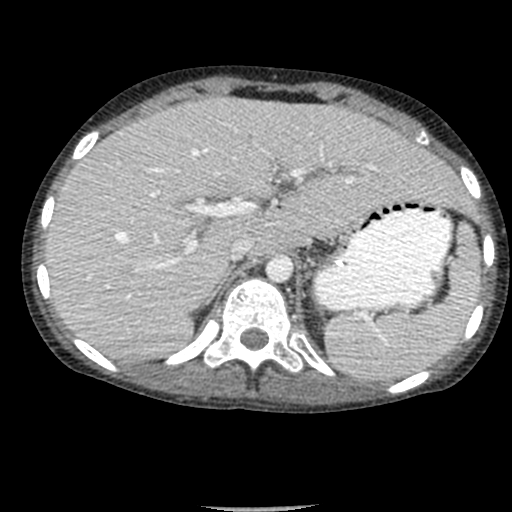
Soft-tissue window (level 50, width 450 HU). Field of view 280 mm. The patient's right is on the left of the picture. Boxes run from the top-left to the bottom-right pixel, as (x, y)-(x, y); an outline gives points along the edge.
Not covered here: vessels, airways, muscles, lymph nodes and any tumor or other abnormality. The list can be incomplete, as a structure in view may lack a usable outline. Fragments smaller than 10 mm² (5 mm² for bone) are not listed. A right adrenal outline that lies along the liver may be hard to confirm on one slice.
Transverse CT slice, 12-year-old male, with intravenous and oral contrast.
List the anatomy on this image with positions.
| Structure | Location |
|---|---|
| Spinal canal | (240, 328)-(267, 349) |
| Liver | outline (211, 97) (328, 105) (374, 118) (398, 130) (448, 165) (467, 189) (477, 209) (478, 220) (459, 209) (427, 200) (403, 199) (384, 203) (332, 238) (275, 247) (236, 262) (193, 313) (193, 334) (179, 349) (151, 360) (126, 362) (112, 359) (69, 327) (54, 300) (47, 244) (60, 190) (76, 163) (117, 130) (160, 108) |
| Spleen | outline (462, 221) (469, 223) (475, 232) (481, 269) (475, 305) (454, 344) (429, 365) (381, 382) (355, 379) (334, 367) (326, 355) (324, 344) (326, 325) (332, 316) (417, 313) (444, 299) (450, 287) (449, 264) (455, 251) (456, 230) |
| Stomach | outline (400, 201) (436, 205) (448, 211) (453, 218) (453, 239) (444, 260) (444, 281) (438, 295) (428, 303) (410, 309) (342, 312) (318, 303) (311, 287) (318, 266) (365, 216) (384, 205) |
| Bones | (37, 265)-(50, 297); (41, 197)-(54, 227); outline (93, 132) (97, 133) (97, 138) (92, 147) (80, 158) (75, 158) (73, 155) (77, 145) (85, 136); outline (77, 339) (82, 340) (98, 351) (111, 363) (115, 369) (110, 370) (89, 358) (75, 344) (74, 341); outline (253, 279) (270, 284) (281, 295) (290, 325) (287, 344) (294, 332) (302, 333) (332, 371) (331, 375) (310, 365) (289, 344) (287, 347) (302, 363) (297, 371) (291, 371) (272, 358) (262, 360) (255, 367) (236, 357) (211, 367) (204, 360) (208, 346) (183, 362) (167, 363) (171, 355) (193, 342) (210, 320) (219, 326) (210, 341) (211, 344) (216, 342) (222, 336) (222, 315) (230, 293) with a hole (250, 327) (258, 327) (267, 333) (269, 340) (261, 349) (250, 350) (240, 342) (240, 334); outline (421, 371) (427, 372) (428, 376) (416, 386) (398, 392) (391, 392) (389, 390) (393, 385); (414, 131)-(429, 147); outline (463, 167) (469, 170) (475, 177) (480, 191) (478, 197) (473, 196) (466, 187) (461, 176) (461, 169); (465, 305)-(482, 338); (483, 236)-(494, 265) |
| Skin surface | outline (218, 65) (331, 72) (388, 86) (425, 104) (465, 143) (487, 177) (510, 233) (510, 296) (490, 344) (459, 381) (439, 391) (345, 411) (276, 413) (208, 409) (161, 401) (84, 375) (64, 364) (46, 345) (26, 304) (21, 269) (26, 220) (46, 172) (80, 126) (123, 90) (166, 72) |